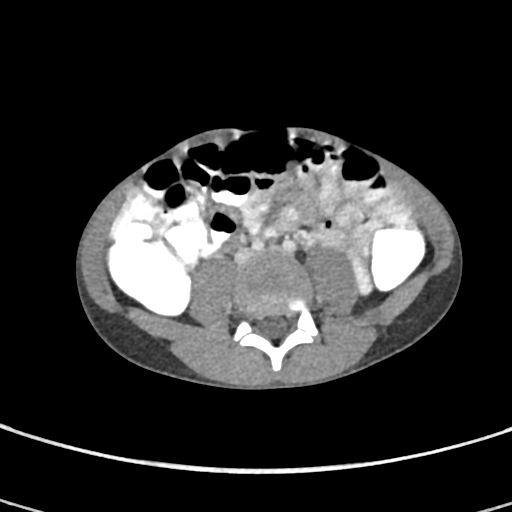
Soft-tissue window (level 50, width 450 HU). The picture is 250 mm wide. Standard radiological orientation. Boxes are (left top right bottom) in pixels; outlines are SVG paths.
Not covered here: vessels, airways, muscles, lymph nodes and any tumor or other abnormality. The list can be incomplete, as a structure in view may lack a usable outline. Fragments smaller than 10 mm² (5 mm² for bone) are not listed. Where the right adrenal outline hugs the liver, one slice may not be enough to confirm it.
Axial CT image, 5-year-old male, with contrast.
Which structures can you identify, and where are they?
Large intestine: outline M163 156H170L176 161L186 190L193 197L208 233L199 263L191 272L187 305L176 316L158 313L118 287L105 259L108 230L135 179L147 165Z; (280 204 299 222); outline M346 145L363 150L379 160L382 167L383 177L387 184L385 188L370 189L362 182L345 181L341 178L339 171V153Z; outline M385 227L418 229L423 234L425 250L416 268L404 281L393 289L381 291L376 287L372 278L371 247L375 231L378 228Z. The small intestine is at outline M266 133L302 134L331 140L341 146L337 153V170L343 182L361 183L369 190H384L393 179L411 196L420 217V227L386 225L373 231L369 245L373 289L368 294L360 293L352 264L342 252L324 244L308 249L305 242L290 231L274 239L254 236L251 240L245 231H241L239 245L232 254L224 252L211 259L201 256L209 241V231L194 196L186 186L175 154L199 142Z. Skeleton at outline M294 300L303 301L311 316L317 333L312 337L311 342L299 343L290 348L283 355L280 368L278 370H274L272 368L270 357L264 351L254 346H243L240 344L239 340L234 339V336L239 325L242 322H246L251 328V333L261 336L273 347L278 348L286 338L298 328L297 323L301 315V311L293 310L289 306L290 302Z. Outer skin contour: outline M290 126L325 130L360 148L385 156L406 168L439 199L453 221L461 246V277L445 314L406 349L344 377L303 387L233 389L204 385L157 373L117 353L90 322L76 283L78 244L98 203L123 178L157 160L181 142L214 130L250 128L263 132Z.